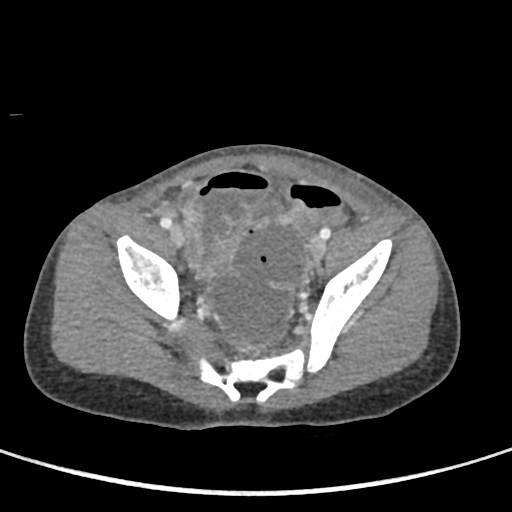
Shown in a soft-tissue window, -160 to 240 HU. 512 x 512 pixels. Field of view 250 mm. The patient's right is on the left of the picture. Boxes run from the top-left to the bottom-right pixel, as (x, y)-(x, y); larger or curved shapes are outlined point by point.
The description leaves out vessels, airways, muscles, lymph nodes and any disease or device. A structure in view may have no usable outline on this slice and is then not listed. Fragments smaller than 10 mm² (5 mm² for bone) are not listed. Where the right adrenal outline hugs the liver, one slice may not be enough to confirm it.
CT, axial slice, 5-year-old female, contrast given.
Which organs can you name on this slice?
Small intestine and large intestine.
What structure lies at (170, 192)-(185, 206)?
Small intestine.
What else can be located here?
- Large intestine: outline (219, 170) (252, 172) (270, 179) (273, 193) (283, 208) (275, 218) (280, 224) (290, 224) (304, 212) (304, 202) (290, 196) (290, 187) (294, 183) (323, 186) (343, 201) (341, 220) (323, 225) (305, 245) (285, 332) (274, 345) (258, 352) (238, 349) (222, 335) (220, 318) (208, 302) (207, 291) (213, 280) (226, 269) (246, 230) (265, 227) (270, 218) (267, 215) (245, 218) (216, 256) (204, 257) (201, 252) (202, 211) (197, 191) (210, 175)
- Bones: outline (125, 235) (138, 245) (159, 256) (176, 273) (179, 300) (174, 318) (168, 319) (153, 310) (128, 285) (120, 265) (117, 247) (117, 241); outline (296, 350) (300, 350) (303, 354) (303, 363) (299, 377) (290, 380) (293, 383) (292, 387) (278, 388) (263, 401) (258, 400) (257, 397) (268, 386) (267, 381) (280, 384) (287, 378) (287, 366) (285, 364) (277, 365) (270, 369) (263, 377) (256, 380) (241, 380) (238, 378) (233, 383) (233, 387) (239, 394) (236, 400) (232, 400) (219, 386) (202, 379) (202, 360) (218, 375) (226, 377) (232, 372) (232, 364) (234, 362) (271, 359); outline (386, 239) (390, 240) (391, 247) (381, 275) (341, 328) (325, 363) (319, 369) (310, 371) (308, 361) (312, 343) (311, 327) (325, 287) (331, 279)
- Skin surface: outline (245, 144) (287, 146) (334, 160) (382, 185) (420, 215) (441, 248) (457, 295) (460, 339) (457, 356) (448, 374) (431, 390) (390, 414) (326, 427) (172, 429) (87, 413) (46, 396) (28, 373) (23, 337) (36, 281) (59, 234) (81, 212) (110, 194) (197, 154)